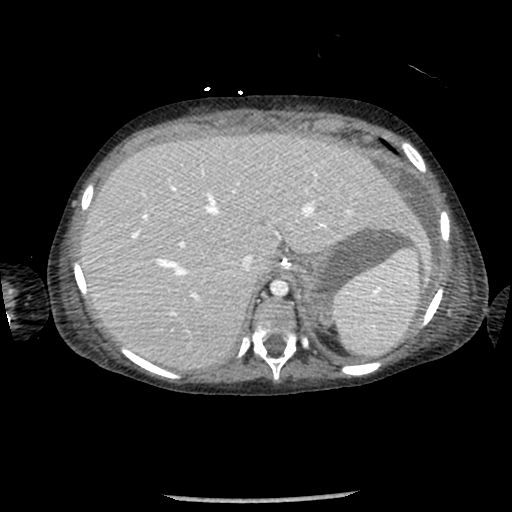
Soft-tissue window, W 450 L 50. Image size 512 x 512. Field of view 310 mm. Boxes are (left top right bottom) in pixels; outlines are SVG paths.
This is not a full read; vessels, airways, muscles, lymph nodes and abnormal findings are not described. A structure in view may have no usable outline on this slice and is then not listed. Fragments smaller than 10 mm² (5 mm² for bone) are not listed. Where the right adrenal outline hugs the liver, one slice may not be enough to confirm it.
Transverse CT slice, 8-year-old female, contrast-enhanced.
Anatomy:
[{"structure": "liver", "location": ["outline M249 134L305 136L349 148L369 158L422 225L430 243L427 272L424 273L419 246L407 236L384 227L359 229L328 247L309 253L292 249L284 238L273 233L278 240L273 257L255 282L235 340L221 359L196 369L145 359L115 337L92 303L80 256L82 236L92 204L112 172L141 150L167 142Z"]},
{"structure": "vertebral canal", "location": ["(264 334 286 353)"]},
{"structure": "esophagus", "location": ["(275 254 296 276)"]},
{"structure": "stomach", "location": ["outline M332 247L334 249L330 258L319 271L314 281L310 284L304 281L297 273L299 259L303 256L317 254Z"]},
{"structure": "spleen", "location": ["outline M404 246L415 247L419 268V294L409 326L398 343L384 353L374 356L350 353L341 341L333 316L336 293L355 276Z"]},
{"structure": "bone", "location": ["(6 315 10 321)", "(74 264 86 293)", "(81 186 93 209)", "outline M123 349L128 350L150 363L175 374L178 377L171 378L162 376L143 368L132 361L122 351Z", "(238 337 249 356)", "outline M259 326L268 330L261 339L262 344L266 350L265 356L267 358L277 359L283 357L284 350L287 345L288 335L291 334L295 337V350L280 367L278 377L276 379L269 364L259 354L254 351V342L252 336L258 330Z", "(343 363 379 375)", "outline M404 144H408L418 153L423 161L425 167L424 171L416 167L410 160L403 148Z", "outline M440 289L442 293L438 306L431 318L424 324L423 322L426 311L432 299Z", "(440 212 449 240)"]},
{"structure": "body surface (skin)", "location": ["outline M238 94H302L360 100L390 112L409 126L447 176L479 246L489 284L505 298V309L497 329L475 334L443 357L371 383L284 395H205L172 391L101 367L76 352L50 326L28 337H18L5 318L7 313L1 299V264L16 263L35 270L44 267L68 198L103 145L128 122L160 106L205 96Z"]}]